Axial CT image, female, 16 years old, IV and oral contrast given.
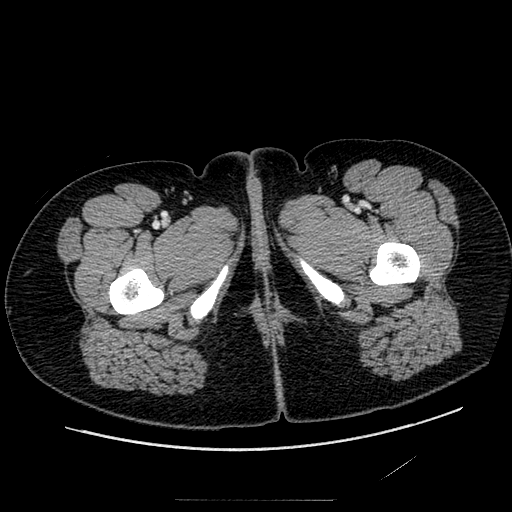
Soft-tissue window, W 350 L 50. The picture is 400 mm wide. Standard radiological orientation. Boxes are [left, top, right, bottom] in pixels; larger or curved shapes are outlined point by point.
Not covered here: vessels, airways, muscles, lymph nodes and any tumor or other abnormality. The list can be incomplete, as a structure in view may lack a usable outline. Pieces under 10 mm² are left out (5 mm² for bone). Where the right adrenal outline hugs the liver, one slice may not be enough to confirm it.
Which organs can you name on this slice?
Right proximal femur and left proximal femur.
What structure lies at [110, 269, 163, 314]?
Right proximal femur.
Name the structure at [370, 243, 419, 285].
Left proximal femur.
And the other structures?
- Other bones: outline 225,266 227,267 227,272 218,288 212,306 205,315 200,318 194,317 191,312 191,306 215,281; outline 302,261 322,277 339,287 342,292 343,298 338,303 329,300 318,290 304,271 301,263
- Skin surface: outline 347,138 406,140 430,148 468,171 497,207 510,232 510,291 493,349 479,370 406,405 361,417 323,423 278,420 260,427 215,431 157,427 114,417 53,391 30,371 12,332 4,302 4,288 12,257 24,232 41,206 63,186 88,172 118,164 167,160 198,170 216,156 231,151 273,147 301,158 320,144